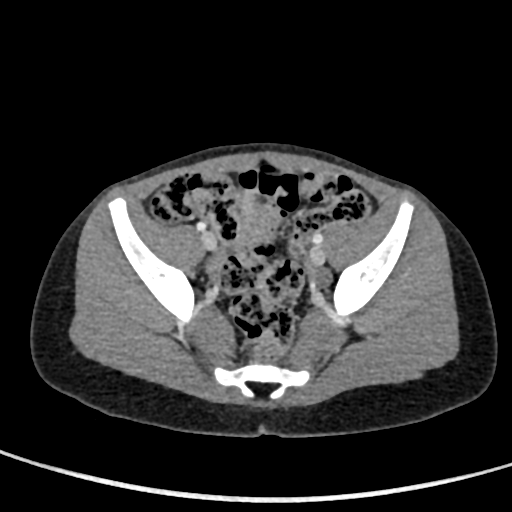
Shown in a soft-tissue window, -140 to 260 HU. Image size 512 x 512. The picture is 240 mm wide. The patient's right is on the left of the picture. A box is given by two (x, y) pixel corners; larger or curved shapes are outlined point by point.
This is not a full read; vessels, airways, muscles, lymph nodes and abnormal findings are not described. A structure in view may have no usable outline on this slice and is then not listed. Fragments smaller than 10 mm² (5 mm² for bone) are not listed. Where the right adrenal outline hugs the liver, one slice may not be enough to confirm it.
Transverse CT slice, girl aged 5, with contrast.
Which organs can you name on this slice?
Large bowel, small bowel, rectum and gonad.
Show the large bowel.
Outline (196, 170) (223, 172) (235, 183) (235, 209) (239, 230) (235, 240) (230, 243) (222, 243) (213, 228) (203, 219) (167, 225) (158, 221) (148, 210) (147, 200) (156, 190) (178, 174); outline (307, 170) (347, 174) (370, 198) (371, 213) (359, 221) (319, 231) (310, 238) (303, 289) (292, 302) (295, 331) (290, 346) (272, 336) (247, 343) (227, 310) (228, 296) (218, 286) (220, 266) (228, 252) (246, 246) (271, 243) (281, 250) (286, 248) (295, 217) (318, 205) (304, 199) (300, 192) (300, 177).
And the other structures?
- Small bowel: outline (261, 165) (272, 165) (296, 172) (299, 176) (296, 189) (301, 202) (293, 213) (282, 220) (277, 236) (231, 248) (230, 245) (238, 240) (241, 232) (241, 217) (238, 209) (239, 189) (236, 177) (242, 171)
- Rectum: outline (268, 338) (280, 341) (285, 348) (285, 354) (281, 360) (275, 363) (258, 362) (252, 354) (252, 346) (258, 340)
- Gonad: (314, 267)-(332, 288)
- Bone: outline (116, 198) (125, 201) (129, 220) (146, 247) (164, 263) (181, 270) (186, 277) (193, 292) (192, 315) (188, 321) (182, 322) (157, 299) (127, 258) (119, 242) (108, 205); outline (255, 364) (271, 365) (280, 370) (288, 370) (291, 372) (306, 371) (309, 376) (302, 385) (289, 385) (283, 390) (283, 393) (280, 396) (273, 398) (271, 396) (272, 393) (282, 386) (279, 381) (247, 379) (243, 383) (252, 393) (251, 396) (248, 396) (245, 395) (236, 385) (224, 385) (220, 383) (215, 375) (215, 370) (217, 368) (227, 371) (234, 371); outline (404, 202) (411, 205) (413, 209) (403, 246) (391, 271) (374, 294) (360, 308) (344, 316) (338, 314) (334, 303) (334, 292) (342, 272) (362, 260) (381, 243) (391, 229) (400, 206)
- Body surface (skin): outline (252, 142) (294, 144) (328, 152) (411, 186) (451, 220) (475, 254) (495, 319) (495, 370) (479, 396) (436, 417) (390, 429) (326, 437) (222, 437) (173, 431) (112, 417) (68, 397) (43, 379) (30, 348) (34, 301) (48, 260) (77, 215) (103, 190) (125, 178) (203, 149)